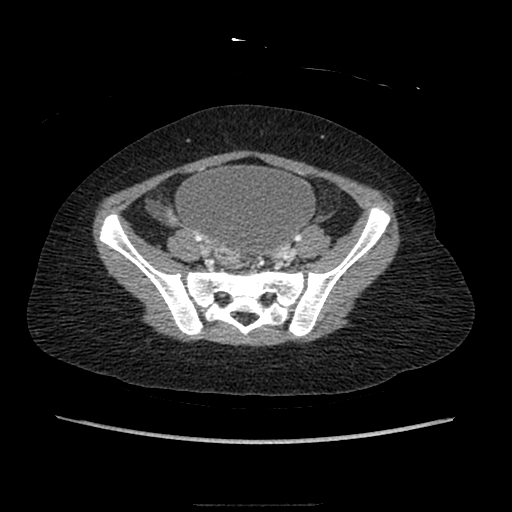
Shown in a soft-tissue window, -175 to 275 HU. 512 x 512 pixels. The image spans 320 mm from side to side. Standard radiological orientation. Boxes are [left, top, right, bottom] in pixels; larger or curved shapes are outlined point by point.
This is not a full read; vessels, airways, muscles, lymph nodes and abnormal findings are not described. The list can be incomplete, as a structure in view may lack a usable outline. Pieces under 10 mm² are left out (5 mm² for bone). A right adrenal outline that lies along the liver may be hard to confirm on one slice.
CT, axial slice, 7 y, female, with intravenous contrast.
Anatomy:
Urinary bladder: outline 227,165 269,167 302,178 314,194 313,214 282,246 261,254 229,247 190,227 181,219 176,207 178,188 196,173
Large intestine: [214, 246, 242, 267]
Bones: outline 112,214 117,216 129,242 154,269 165,274 175,275 178,273 180,275 179,278 202,325 198,333 188,334 182,331 152,281 130,259 99,238 104,220; outline 210,269 216,273 223,272 234,276 249,276 267,271 290,274 300,272 303,276 303,287 294,302 287,306 283,321 265,323 243,333 226,321 208,319 205,313 212,304 206,307 198,304 188,291 188,274 208,272 with a hole 220,290 228,292 234,299 223,309 212,301 211,292 with a hole 266,291 275,291 279,303 263,309 256,298 with a hole 245,305 247,309 259,315 259,318 248,326 243,326 229,314; outline 373,208 383,210 389,216 381,235 336,280 311,329 303,335 295,335 289,328 295,309 307,289 308,274 310,272 328,272 344,260 360,238
Skin surface: outline 229,104 289,108 331,120 372,142 418,182 431,204 437,235 457,264 473,301 471,327 454,350 433,363 361,391 338,395 264,396 137,387 64,363 36,344 28,328 28,299 46,236 68,196 102,163 142,136 194,112